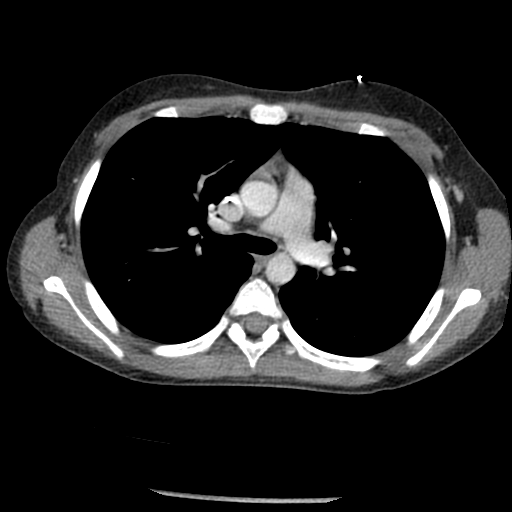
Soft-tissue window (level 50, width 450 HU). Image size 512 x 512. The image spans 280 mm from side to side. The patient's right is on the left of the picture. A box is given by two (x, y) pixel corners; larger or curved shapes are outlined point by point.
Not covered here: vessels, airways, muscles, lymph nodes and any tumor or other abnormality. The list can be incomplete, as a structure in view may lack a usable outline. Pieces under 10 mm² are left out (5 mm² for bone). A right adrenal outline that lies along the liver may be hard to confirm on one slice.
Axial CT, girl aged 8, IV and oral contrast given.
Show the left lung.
Outline (293, 124) (386, 138) (420, 170) (427, 183) (443, 231) (441, 272) (434, 291) (411, 328) (398, 341) (380, 351) (367, 355) (342, 355) (321, 349) (309, 343) (294, 328) (280, 302) (281, 288) (303, 266) (315, 272) (316, 280) (339, 272) (359, 271) (350, 263) (334, 263) (332, 258) (336, 253) (338, 234) (329, 219) (329, 237) (316, 237) (316, 189) (311, 179) (286, 156) (282, 148) with a hole (343, 245) (352, 251) (348, 256) (341, 251).
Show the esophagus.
At (258, 255)-(270, 266).
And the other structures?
Right lung: outline (210, 116) (239, 118) (262, 126) (284, 125) (280, 147) (233, 191) (216, 203) (209, 203) (205, 212) (205, 224) (216, 234) (247, 234) (272, 242) (268, 253) (247, 253) (253, 260) (251, 272) (212, 327) (192, 339) (166, 343) (140, 335) (126, 326) (98, 292) (84, 261) (82, 215) (102, 163) (125, 134) (152, 118) with a hole (232, 158) (236, 160) (206, 180) (198, 204) (191, 193) (199, 175) (213, 171) with a hole (191, 225) (200, 229) (204, 237) (201, 241) (198, 236) (186, 233) with a hole (198, 241) (203, 254) (197, 257) (193, 247) with a hole (156, 245) (177, 245) (178, 248) (171, 252) (146, 251)
Spinal canal: (246, 314)-(266, 333)
Bones: outline (51, 276) (56, 276) (62, 281) (74, 305) (94, 327) (99, 330) (121, 351) (122, 355) (120, 357) (82, 321) (66, 298) (60, 293) (48, 291) (45, 288) (43, 283) (44, 280); outline (96, 162) (98, 162) (99, 164) (96, 177) (91, 186) (91, 189) (89, 191) (79, 218) (76, 221) (74, 209) (79, 188) (85, 176); outline (87, 283) (94, 288) (100, 299) (113, 317) (116, 327) (115, 332) (109, 329) (93, 310) (86, 293) (85, 285); (156, 107)-(177, 115); outline (223, 317) (227, 320) (226, 325) (207, 348) (183, 356) (165, 356) (156, 351) (161, 346) (182, 344) (199, 338) (218, 325); outline (234, 323) (240, 326) (245, 334) (245, 339) (253, 344) (261, 342) (263, 340) (262, 336) (265, 331) (271, 325) (277, 324) (277, 338) (257, 358) (253, 367) (250, 365) (247, 356) (238, 344) (228, 334) (229, 329); outline (256, 279) (259, 279) (265, 283) (271, 291) (275, 306) (281, 313) (280, 316) (274, 317) (271, 315) (265, 315) (257, 310) (238, 314) (231, 311) (240, 291) (247, 284); (252, 104)-(287, 123); outline (285, 321) (289, 323) (293, 330) (305, 342) (318, 350) (336, 356) (349, 358) (367, 358) (375, 360) (376, 362) (364, 371) (339, 370) (305, 358) (301, 356) (297, 351) (292, 353) (288, 352) (286, 347) (292, 344) (282, 326); (359, 124)-(383, 135); outline (467, 288) (477, 289) (480, 293) (479, 300) (476, 303) (468, 305) (458, 311) (447, 323) (431, 347) (416, 363) (412, 365) (407, 363) (407, 361) (414, 356) (433, 337) (450, 314) (461, 292); outline (441, 290) (443, 291) (443, 294) (441, 296) (440, 307) (438, 312) (428, 328) (412, 343) (410, 341) (410, 335) (414, 326) (423, 314) (433, 296); outline (431, 178) (434, 179) (437, 183) (447, 206) (450, 222) (448, 235) (446, 234) (444, 229) (436, 203) (430, 189) (429, 181)
Skin surface: outline (166, 74) (197, 74) (276, 90) (299, 90) (344, 80) (367, 80) (406, 90) (433, 106) (495, 182) (510, 212) (510, 299) (495, 334) (480, 348) (434, 375) (403, 387) (364, 394) (276, 387) (145, 383) (94, 365) (43, 336) (27, 320) (8, 284) (6, 260) (14, 234) (29, 211) (51, 189) (65, 155) (96, 112) (129, 86)